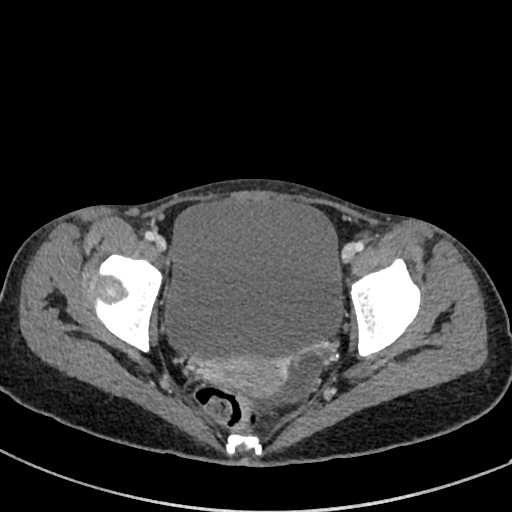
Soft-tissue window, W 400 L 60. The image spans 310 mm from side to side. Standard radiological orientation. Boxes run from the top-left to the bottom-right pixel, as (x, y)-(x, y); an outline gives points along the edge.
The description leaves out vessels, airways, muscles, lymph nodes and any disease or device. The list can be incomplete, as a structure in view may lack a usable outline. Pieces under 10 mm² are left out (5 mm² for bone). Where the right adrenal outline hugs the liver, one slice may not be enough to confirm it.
Pediatric CT, axial slice, girl, 15 years old, contrast given.
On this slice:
| Label | Position |
|---|---|
| Right femoral head | (107, 286)-(116, 297) |
| Urinary bladder | outline (216, 200) (298, 202) (317, 208) (329, 219) (337, 236) (341, 277) (341, 315) (333, 335) (277, 359) (247, 353) (195, 358) (170, 344) (165, 330) (165, 305) (173, 269) (174, 223) (189, 206) |
| Rectum | (192, 385)-(258, 434) |
| Uterus and cervix | outline (241, 355) (261, 357) (270, 361) (282, 361) (287, 367) (287, 376) (284, 383) (274, 393) (265, 397) (251, 396) (215, 383) (211, 373) (205, 367) (205, 363) |
| Gonad (ovary) | (295, 350)-(323, 377) |
| Other bones | outline (114, 254) (145, 260) (161, 275) (149, 317) (147, 351) (112, 333) (96, 313) (98, 299) (111, 304) (128, 295) (119, 279) (113, 275) (100, 273) (100, 266); outline (231, 435) (239, 435) (245, 437) (252, 436) (257, 438) (257, 442) (261, 447) (261, 452) (257, 454) (253, 447) (248, 447) (242, 441) (234, 447) (234, 451) (232, 453) (229, 453) (226, 449) (226, 446) (228, 443) (228, 438); outline (396, 259) (403, 261) (410, 279) (420, 292) (418, 311) (402, 333) (390, 344) (363, 356) (358, 351) (358, 324) (351, 296) (352, 285) (364, 276) (389, 267) |
| Skin surface | outline (241, 178) (302, 184) (366, 208) (423, 220) (455, 238) (485, 269) (510, 312) (510, 390) (482, 416) (439, 437) (370, 455) (274, 469) (228, 467) (121, 445) (69, 427) (1, 393) (1, 280) (15, 254) (30, 236) (48, 222) (80, 208) (149, 202) (188, 188) |